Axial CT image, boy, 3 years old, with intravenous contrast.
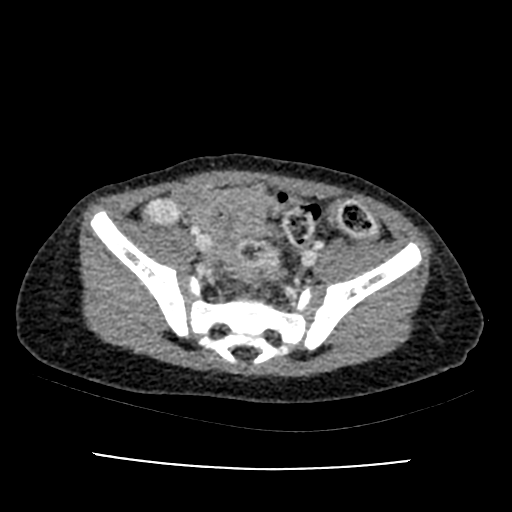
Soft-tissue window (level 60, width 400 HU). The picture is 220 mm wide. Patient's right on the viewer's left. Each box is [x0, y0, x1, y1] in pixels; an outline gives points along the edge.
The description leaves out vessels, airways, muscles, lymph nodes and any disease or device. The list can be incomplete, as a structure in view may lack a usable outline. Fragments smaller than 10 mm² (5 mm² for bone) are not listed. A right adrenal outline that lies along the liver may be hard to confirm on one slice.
Outlined structures:
Small intestine at outline 261,180 271,191 269,216 277,226 277,233 274,237 239,239 234,247 234,257 246,268 285,266 288,271 270,283 250,286 219,271 211,256 212,236 201,225 183,220 180,207 170,193 181,187 231,187. The large intestine is at outline 156,198 169,198 174,201 179,210 179,218 174,224 165,227 153,227 146,224 141,219 140,212 142,207 150,200; outline 242,239 265,240 270,242 278,249 281,255 281,261 278,264 272,266 247,266 241,264 236,257 236,246 238,242; outline 279,190 289,191 305,200 316,201 322,206 323,211 317,223 313,239 305,249 296,247 286,237 281,220 279,218 274,218 271,214 274,194; outline 341,197 357,199 373,211 382,230 381,237 377,241 363,241 349,234 331,229 328,226 325,218 326,210 335,200. The bones are at outline 100,211 104,211 116,228 141,252 155,262 175,270 178,287 184,300 188,328 186,335 180,336 174,331 147,287 94,231 90,223; outline 411,242 420,251 419,262 356,303 313,349 304,344 305,331 299,341 288,343 278,330 266,328 258,336 278,350 285,346 285,353 255,363 262,350 252,344 240,343 227,349 234,359 231,362 200,343 205,336 216,341 232,334 226,323 217,321 206,333 196,333 192,329 192,304 201,300 207,304 257,302 279,312 299,314 307,331 323,304 329,286 372,270; [190, 277, 199, 295]; [297, 288, 310, 310]. Skin surface at outline 221,154 266,156 353,174 383,188 416,210 454,256 479,307 481,330 469,353 452,368 420,381 368,395 311,403 260,403 203,396 137,394 79,379 37,359 18,334 18,293 36,253 69,211 84,197 104,186 185,160.